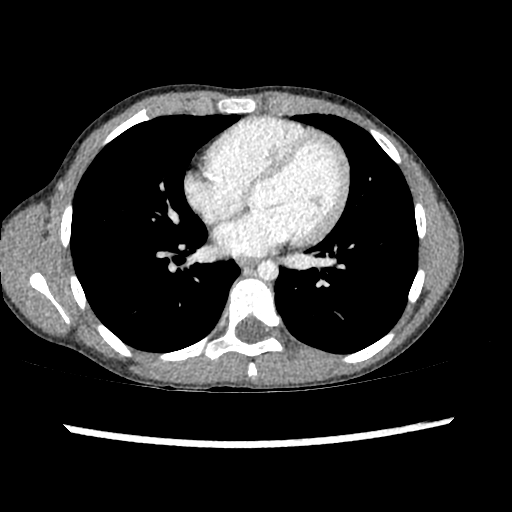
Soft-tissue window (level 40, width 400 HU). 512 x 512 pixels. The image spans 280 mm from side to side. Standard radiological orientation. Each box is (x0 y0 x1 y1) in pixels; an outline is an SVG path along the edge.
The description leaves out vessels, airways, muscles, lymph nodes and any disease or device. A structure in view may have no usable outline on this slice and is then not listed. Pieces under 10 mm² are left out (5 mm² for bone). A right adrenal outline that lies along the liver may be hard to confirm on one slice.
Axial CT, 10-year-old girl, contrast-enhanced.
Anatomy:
Right lung: outline M161 116H233L236 119L196 149L183 174V195L190 210L205 227V240L192 251L185 243H179L176 251L159 249L154 257L167 259V270L171 274L177 271L184 273L195 264L229 260L239 272L229 286L215 324L207 333L180 349L148 351L123 341L94 312L74 268L70 239L74 197L94 159L123 132Z with a hole M162 178L166 187L164 194L157 186Z with a hole M166 197L180 215L178 226L165 215Z; (174 256 184 264). The heart is at outline M249 114L274 116L313 127L335 140L345 154L349 181L343 208L332 228L309 246L260 256L230 255L212 240L203 221L186 199L185 177L197 153Z. Spinal canal at (235 318 269 344). Esophagus: (235 258 259 268). The left lung is at outline M309 114L336 116L362 128L399 169L413 206L417 266L403 310L386 333L349 353H335L301 341L290 332L276 306L274 287L282 269L299 272L314 268L327 275V268H346L338 259L337 242L330 251L322 254L321 249L315 248L334 229L346 207L350 193V161L342 144L331 133L300 120Z with a hole M320 277L331 285L317 288L314 284Z. Bones: outline M36 272L43 276L53 298L68 317V323L64 320L50 299L32 287L30 284L29 279Z; (60 206 71 246); (70 276 85 308); outline M100 325L105 327L120 340L130 354H121L105 341L98 330V327Z; outline M143 109L145 110V114L148 118L147 119L131 125L110 140L105 142L108 135L114 129Z; outline M204 339H206L205 343L198 355L188 357L183 360L173 361L164 360L161 357L164 354L181 350Z; outline M251 278L262 282L269 290L273 310L279 321L276 325L269 326L251 312L235 325L234 335L247 344L273 338L280 344L281 349L279 351H265L252 356L236 351H227L213 359L208 357L205 353L208 344L224 336L228 329L232 290L240 281Z; (219 99 255 112); (248 363 256 375); outline M389 334L393 335L390 341L371 357L359 362L345 361L344 359L346 357L370 346Z; outline M372 130L383 135L393 145L399 155V162L395 161L384 150L372 134Z; (408 270 424 301); (415 204 426 237). The skin surface is at outline M174 84L229 88L296 86L322 90L359 105L414 151L455 213L463 242V259L447 301L412 344L378 369L334 385L286 391L238 388L185 391L149 387L124 379L80 353L44 339L16 316L1 296V220L52 178L77 138L100 115L136 93Z.